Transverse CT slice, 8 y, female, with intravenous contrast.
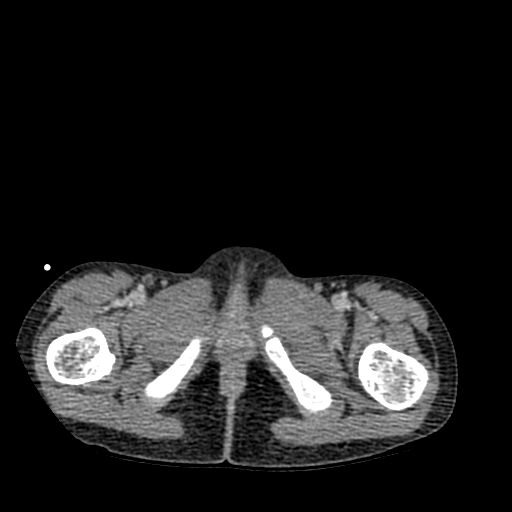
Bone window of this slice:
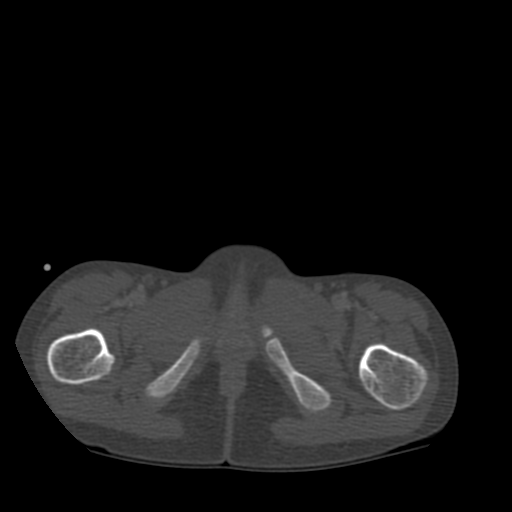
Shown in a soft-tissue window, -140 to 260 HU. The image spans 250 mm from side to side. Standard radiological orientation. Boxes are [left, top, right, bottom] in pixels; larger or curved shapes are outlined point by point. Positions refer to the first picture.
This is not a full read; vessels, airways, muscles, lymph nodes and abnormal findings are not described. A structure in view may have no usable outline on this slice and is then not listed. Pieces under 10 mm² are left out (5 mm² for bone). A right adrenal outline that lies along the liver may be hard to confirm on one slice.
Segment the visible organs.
The right proximal femur is at outline 87,328 96,328 105,336 109,350 115,358 112,372 108,376 80,383 69,384 58,381 50,372 46,360 46,352 50,343 58,336. Left proximal femur at outline 371,343 380,343 393,348 412,357 422,366 426,375 425,387 421,395 410,405 400,409 388,407 376,399 362,384 357,373 358,363 365,347. Other bones: outline 195,339 199,340 199,351 189,369 174,390 159,398 155,398 153,396 148,395 146,392 146,387 148,384 168,369 190,343; [262, 327, 272, 337]; outline 274,337 279,340 291,365 300,373 315,381 328,392 331,401 327,407 314,412 303,406 298,401 287,376 270,358 266,351 266,342. Skin surface at outline 234,246 263,249 299,274 386,276 405,282 422,293 445,324 455,351 457,389 453,409 445,423 422,439 367,461 300,471 148,464 117,457 75,436 42,396 19,349 20,327 41,293 67,270 88,262 125,262 184,271 217,251.